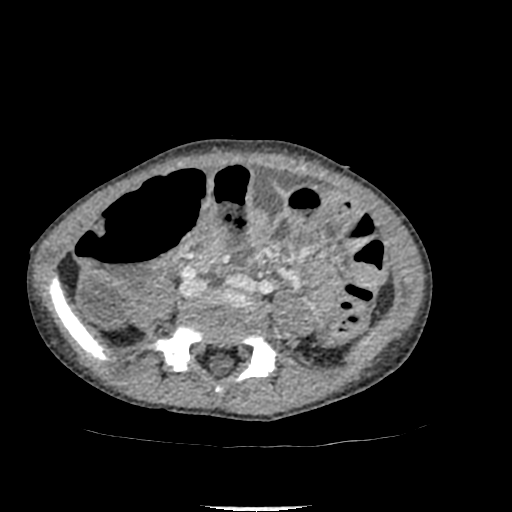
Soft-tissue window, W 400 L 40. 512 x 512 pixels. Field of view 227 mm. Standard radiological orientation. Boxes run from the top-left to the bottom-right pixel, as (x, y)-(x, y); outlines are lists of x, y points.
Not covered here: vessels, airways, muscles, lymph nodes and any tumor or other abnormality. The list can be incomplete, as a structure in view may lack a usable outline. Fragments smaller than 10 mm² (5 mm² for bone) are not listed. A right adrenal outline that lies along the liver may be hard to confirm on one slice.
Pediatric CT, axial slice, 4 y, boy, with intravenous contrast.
Anatomy:
[{"structure": "large intestine", "location": ["outline (179, 167) (199, 168) (208, 177) (208, 193) (197, 225) (156, 270) (122, 325) (116, 328) (96, 325) (84, 315) (76, 301) (76, 286) (81, 272) (72, 254) (76, 237) (100, 210) (118, 196) (154, 174)", "(318, 282)-(376, 346)"]},
{"structure": "small intestine", "location": ["outline (229, 162) (291, 168) (358, 197) (379, 224) (387, 242) (388, 273) (382, 285) (376, 288) (345, 279) (333, 310) (320, 324) (306, 294) (273, 280) (263, 272) (230, 274) (216, 280) (206, 279) (190, 267) (173, 277) (161, 273) (160, 268) (200, 224) (210, 195) (212, 169)"]},
{"structure": "bones", "location": ["outline (55, 278) (58, 282) (65, 302) (71, 312) (97, 344) (102, 348) (101, 351) (105, 356) (105, 359) (95, 357) (90, 352) (85, 350) (63, 324) (54, 307) (50, 293) (50, 286)", "outline (181, 327) (189, 328) (199, 333) (201, 338) (198, 341) (192, 342) (189, 345) (188, 352) (190, 358) (186, 363) (187, 368) (180, 371) (175, 371) (173, 366) (167, 363) (164, 353) (160, 349) (156, 348) (156, 343) (159, 340) (168, 340) (172, 338) (175, 332)", "outline (250, 337) (260, 337) (275, 353) (273, 363) (274, 368) (266, 376) (253, 376) (238, 380) (239, 376) (251, 363) (251, 357) (254, 347) (244, 341)"]},
{"structure": "skin surface", "location": ["outline (210, 139) (275, 140) (311, 149) (364, 178) (403, 213) (423, 245) (432, 285) (429, 310) (421, 334) (409, 355) (395, 370) (366, 389) (327, 405) (280, 419) (248, 421) (177, 413) (123, 401) (79, 377) (50, 350) (35, 324) (27, 288) (30, 253) (41, 234) (65, 210) (96, 188) (168, 150)"]}]